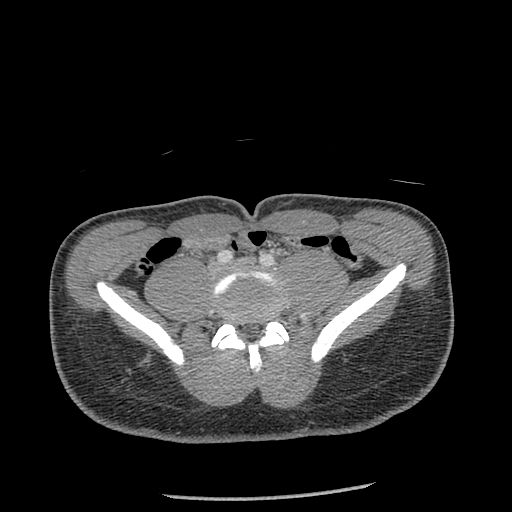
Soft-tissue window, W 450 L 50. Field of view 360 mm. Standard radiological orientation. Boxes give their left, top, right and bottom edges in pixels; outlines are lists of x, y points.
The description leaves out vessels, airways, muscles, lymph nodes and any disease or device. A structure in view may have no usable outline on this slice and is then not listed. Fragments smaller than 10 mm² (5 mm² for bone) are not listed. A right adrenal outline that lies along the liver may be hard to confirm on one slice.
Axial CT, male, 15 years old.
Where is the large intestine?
Outline (252, 228) (266, 229) (290, 236) (304, 236) (317, 233) (338, 234) (346, 238) (356, 248) (362, 262) (359, 267) (349, 269) (328, 248) (295, 247) (275, 240) (268, 241) (251, 251) (234, 251) (230, 246) (232, 238) (243, 230).
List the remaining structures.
- Small intestine: outline (192, 233) (228, 234) (231, 237) (223, 247) (203, 253) (186, 252) (164, 262) (149, 274) (142, 275) (135, 271) (134, 264) (136, 260) (150, 243) (165, 236)
- Bones: outline (100, 283) (103, 283) (112, 289) (136, 311) (158, 324) (168, 335) (170, 341) (181, 350) (183, 360) (180, 363) (173, 361) (151, 337) (113, 310) (98, 292) (98, 285); outline (224, 324) (230, 324) (234, 328) (236, 335) (243, 343) (242, 348) (236, 349) (232, 347) (227, 347) (221, 349) (212, 345) (212, 340) (216, 332); left=217, top=278, right=229, bottom=289; outline (251, 345) (257, 347) (260, 357) (261, 363) (257, 369) (251, 367) (250, 365) (250, 355) (248, 347); outline (270, 322) (277, 322) (283, 326) (288, 335) (288, 339) (286, 341) (281, 344) (275, 343) (267, 346) (262, 345) (260, 343) (261, 339) (265, 335) (266, 327); outline (400, 264) (405, 267) (405, 274) (396, 286) (352, 321) (336, 337) (327, 352) (320, 359) (316, 361) (314, 360) (312, 357) (312, 347) (328, 323) (355, 301) (370, 292) (387, 274)
- Skin surface: outline (280, 194) (388, 200) (418, 210) (435, 225) (449, 260) (453, 338) (445, 366) (429, 392) (413, 406) (369, 429) (269, 441) (180, 443) (122, 433) (87, 416) (62, 384) (50, 338) (50, 276) (64, 239) (86, 220) (115, 210) (196, 196) (228, 198) (249, 208)